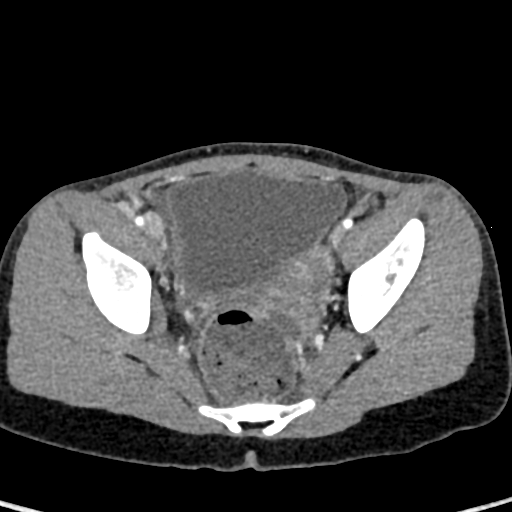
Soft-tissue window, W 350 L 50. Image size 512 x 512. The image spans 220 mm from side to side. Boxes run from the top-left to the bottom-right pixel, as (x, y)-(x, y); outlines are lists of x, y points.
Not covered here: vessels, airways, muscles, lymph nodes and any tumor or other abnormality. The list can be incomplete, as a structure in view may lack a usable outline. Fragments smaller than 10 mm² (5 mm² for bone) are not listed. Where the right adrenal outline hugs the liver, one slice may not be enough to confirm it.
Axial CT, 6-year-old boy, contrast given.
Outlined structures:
Urinary bladder at outline (235, 168) (336, 184) (345, 192) (345, 205) (316, 247) (291, 271) (246, 290) (198, 297) (188, 293) (180, 280) (178, 248) (166, 195) (173, 185) (184, 180). The rectum is at outline (232, 308) (249, 310) (277, 329) (288, 342) (294, 355) (296, 374) (291, 389) (285, 395) (226, 405) (209, 390) (198, 362) (200, 337) (214, 314). The large intestine is at outline (267, 304) (292, 306) (297, 308) (301, 312) (306, 329) (302, 340) (296, 347) (294, 347) (289, 342) (281, 330) (258, 314) (256, 309) (260, 306); (297, 246)-(329, 285). The bones are at outline (90, 232) (95, 232) (104, 242) (141, 264) (147, 271) (151, 281) (149, 320) (143, 332) (135, 334) (118, 327) (102, 313) (94, 301) (87, 284) (87, 270) (82, 252) (83, 237); outline (308, 399) (312, 400) (314, 403) (312, 408) (292, 418) (279, 431) (271, 435) (267, 435) (263, 431) (274, 422) (273, 419) (256, 421) (239, 420) (237, 424) (240, 430) (238, 432) (233, 432) (223, 422) (205, 415) (199, 410) (201, 406) (221, 409) (234, 408) (254, 403) (291, 406); outline (414, 218) (419, 220) (424, 231) (423, 249) (418, 266) (388, 311) (369, 330) (359, 332) (352, 322) (348, 308) (350, 277) (356, 269) (383, 250). Skin surface at outline (226, 142) (283, 142) (314, 146) (376, 166) (433, 176) (455, 188) (480, 217) (495, 253) (503, 298) (510, 316) (510, 405) (480, 427) (408, 453) (286, 471) (228, 472) (140, 465) (85, 455) (2, 431) (1, 244) (20, 219) (41, 198) (64, 185) (181, 150).